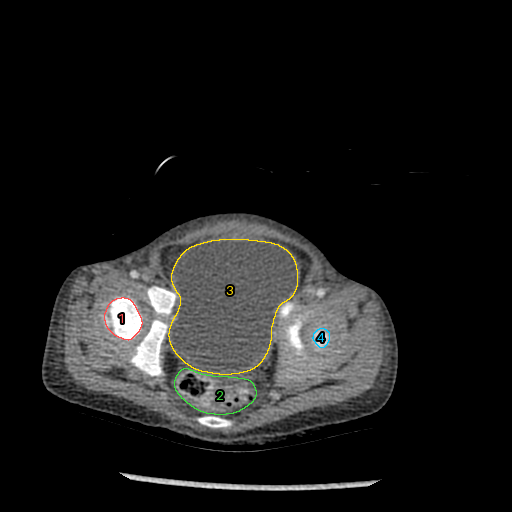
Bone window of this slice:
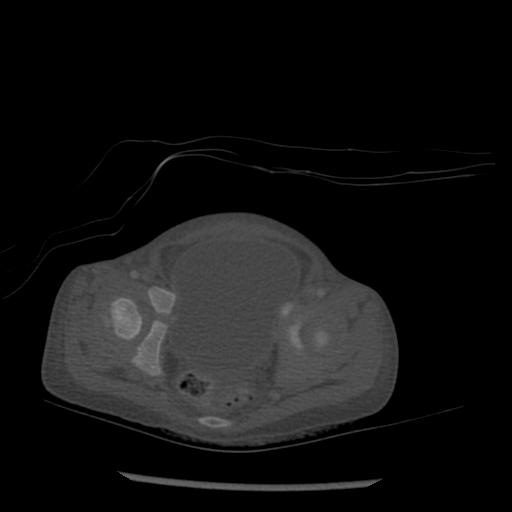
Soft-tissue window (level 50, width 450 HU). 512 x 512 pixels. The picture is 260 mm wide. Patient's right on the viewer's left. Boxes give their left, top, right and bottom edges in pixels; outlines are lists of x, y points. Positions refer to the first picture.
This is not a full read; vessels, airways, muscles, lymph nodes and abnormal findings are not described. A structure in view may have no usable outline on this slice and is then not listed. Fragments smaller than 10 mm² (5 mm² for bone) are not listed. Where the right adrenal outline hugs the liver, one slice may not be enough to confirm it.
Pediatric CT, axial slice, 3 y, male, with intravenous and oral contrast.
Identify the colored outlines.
1: right femoral head
2: rectum
3: urinary bladder
4: left femoral head
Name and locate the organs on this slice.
- Urinary bladder: outline (219, 239) (278, 244) (291, 254) (297, 269) (296, 289) (275, 313) (271, 340) (264, 358) (250, 370) (231, 374) (191, 367) (175, 353) (168, 336) (180, 304) (180, 297) (171, 281) (177, 259) (191, 246); 35.4 cm²
- Rectum: outline (183, 368) (207, 375) (248, 379) (255, 387) (255, 398) (247, 406) (233, 413) (214, 414) (200, 411) (181, 398) (175, 390) (175, 377); 7.1 cm²
- Right femoral head: left=104, top=297, right=142, bottom=340; 3.2 cm²
- Left femoral head: left=312, top=328, right=329, bottom=347
- Other bones: outline (155, 320) (162, 322) (167, 327) (165, 329) (163, 338) (159, 345) (160, 347) (158, 354) (158, 364) (161, 372) (157, 375) (151, 375) (137, 366) (132, 361) (132, 358) (137, 354) (137, 347) (141, 344) (144, 338) (149, 333) (152, 324); left=148, top=287, right=175, bottom=313; left=199, top=417, right=230, bottom=427; left=281, top=304, right=291, bottom=315; left=289, top=325, right=301, bottom=348
- Skin surface: outline (221, 213) (255, 214) (293, 229) (315, 245) (339, 271) (378, 295) (391, 318) (397, 343) (395, 381) (389, 397) (380, 408) (360, 419) (303, 437) (260, 445) (219, 445) (187, 439) (82, 407) (50, 391) (42, 374) (43, 354) (52, 309) (67, 277) (84, 265) (131, 252) (179, 224)